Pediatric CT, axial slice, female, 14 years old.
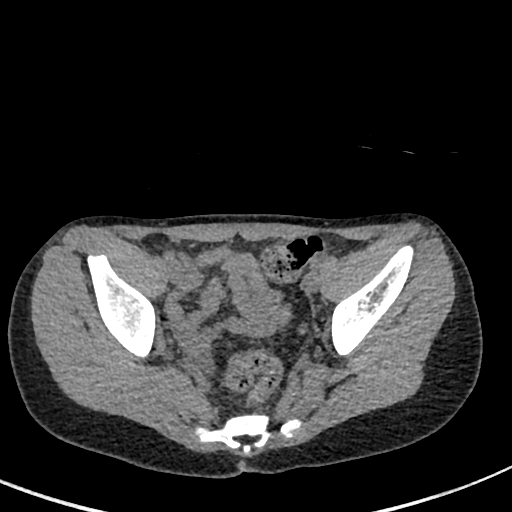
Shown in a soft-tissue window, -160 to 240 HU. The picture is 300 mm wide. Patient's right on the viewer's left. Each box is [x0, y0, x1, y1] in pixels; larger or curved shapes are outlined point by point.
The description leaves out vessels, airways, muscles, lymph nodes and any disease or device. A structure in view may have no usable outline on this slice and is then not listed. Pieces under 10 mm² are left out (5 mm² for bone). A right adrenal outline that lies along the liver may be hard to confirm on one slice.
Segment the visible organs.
Small bowel at outline 224,244 255,257 268,285 282,292 288,300 292,317 282,329 265,338 223,330 211,344 216,370 207,377 179,348 167,323 164,306 197,254 with a hole 217,263 229,275 227,286 241,317 227,316 202,328 200,325 218,311 226,296 219,277 214,274 210,278 197,300 198,311 185,313 177,302 203,282 204,275 197,269 199,266. The large bowel is at outline 252,347 268,348 273,351 281,360 285,372 280,385 264,404 253,409 245,409 246,395 244,393 230,395 220,388 219,383 229,356 235,350; [259, 234, 326, 285]; [295, 323, 308, 336]. The bone is at outline 91,255 104,255 115,274 151,304 154,310 155,326 151,347 146,355 139,356 127,349 104,323 88,264 88,257; outline 254,415 265,416 267,418 264,431 269,435 261,446 257,446 255,444 262,438 261,433 253,435 248,433 233,435 231,438 239,444 237,447 234,448 220,440 202,441 200,439 200,434 198,433 198,429 200,428 208,432 219,431 222,430 225,427 226,423 232,418; [281, 420, 299, 437]; outline 405,246 412,249 411,261 407,277 396,298 358,344 348,353 340,354 333,343 331,329 336,306 369,283. Body surface (skin): outline 392,213 423,216 447,235 471,276 481,324 482,354 475,384 456,413 428,436 395,451 325,467 272,475 209,479 143,469 75,447 49,433 26,408 8,352 7,329 12,297 28,262 66,224 79,218 101,215 173,218 200,214 287,214 353,218.